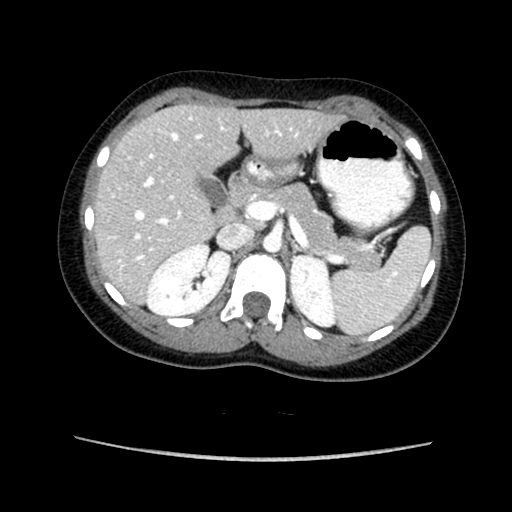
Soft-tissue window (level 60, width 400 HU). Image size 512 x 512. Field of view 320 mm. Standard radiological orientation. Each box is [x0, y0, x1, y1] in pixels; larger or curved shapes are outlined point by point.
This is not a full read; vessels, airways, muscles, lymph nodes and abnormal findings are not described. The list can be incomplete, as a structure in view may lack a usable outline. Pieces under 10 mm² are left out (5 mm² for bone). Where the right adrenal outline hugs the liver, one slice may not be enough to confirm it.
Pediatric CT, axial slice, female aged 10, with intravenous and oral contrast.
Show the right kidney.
Outline 194,244 207,244 208,257 216,251 229,254 230,264 221,288 207,305 193,313 177,316 154,313 148,308 146,301 148,284 153,273 165,259.
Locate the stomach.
Outline 249,156 256,156 268,164 276,164 289,160 296,160 299,164 299,168 298,171 283,184 276,187 263,187 251,182 242,171 242,163; outline 349,119 369,122 391,136 403,153 413,183 413,194 406,208 392,221 371,232 358,232 337,216 316,173 316,153 322,138 331,128.
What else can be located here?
Liver: outline 182,104 241,111 300,109 344,118 305,150 283,158 255,153 240,129 235,142 239,151 212,171 199,172 195,177 197,191 212,214 214,231 206,239 187,244 162,259 147,280 144,302 137,304 114,285 100,261 95,235 98,189 108,160 123,136 152,114
Gallbladder: outline 202,174 212,175 218,179 224,186 227,192 227,201 222,206 213,205 200,192 197,185 197,178
Duodenum: outline 237,171 241,172 246,179 248,183 247,188 245,192 233,203 235,216 224,225 218,226 215,219 215,213 218,210 221,210 227,206 230,198 228,181 230,176
Pancreas: outline 293,183 305,185 315,206 332,219 332,228 338,238 342,236 359,238 372,246 380,257 379,267 350,268 347,260 337,253 318,255 312,252 309,249 308,238 296,217 273,201 256,199 248,203 244,209 247,216 265,223 263,229 256,230 237,221 235,204 246,194 250,185 261,189 274,189
Spinal canal: outline 251,293 261,293 267,298 269,302 269,308 265,314 258,317 254,317 246,313 243,307 243,301 244,298
Left adrenal gland: [290, 239, 306, 253]
Left kidney: outline 298,255 313,256 322,260 326,265 335,317 335,321 331,326 323,327 313,323 298,308 294,301 290,275 294,259
Spleen: outline 414,226 427,229 430,250 413,295 403,309 382,326 365,333 347,334 337,320 332,277 341,270 378,270 390,258 400,237
Skeleton: [84, 207, 94, 229]; [97, 147, 109, 166]; [105, 282, 125, 304]; [167, 317, 192, 327]; outline 256,254 274,259 280,265 285,276 285,301 281,312 281,327 278,330 267,316 271,301 266,294 260,291 249,291 243,296 243,312 239,317 232,317 225,321 220,317 231,296 231,289 238,266 249,256; [304, 327, 321, 339]; [368, 325, 393, 341]; [405, 138, 421, 159]; [421, 260, 434, 286]; [430, 191, 440, 213]
Outer skin contour: outline 183,70 215,70 267,78 350,78 391,92 419,117 449,170 465,226 465,266 459,302 447,330 427,354 405,369 362,381 315,381 250,365 192,369 124,351 86,318 66,287 58,259 58,217 68,176 88,140 129,94 158,76